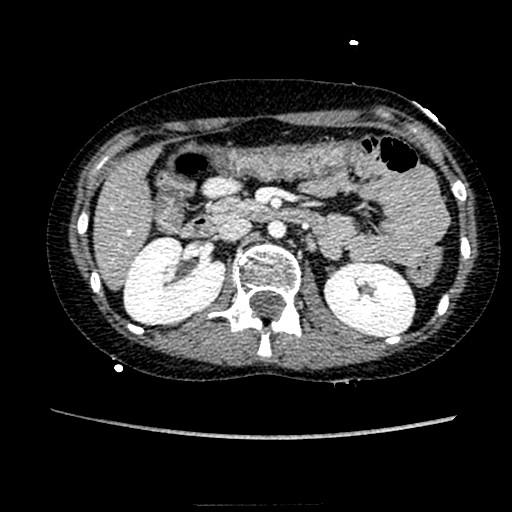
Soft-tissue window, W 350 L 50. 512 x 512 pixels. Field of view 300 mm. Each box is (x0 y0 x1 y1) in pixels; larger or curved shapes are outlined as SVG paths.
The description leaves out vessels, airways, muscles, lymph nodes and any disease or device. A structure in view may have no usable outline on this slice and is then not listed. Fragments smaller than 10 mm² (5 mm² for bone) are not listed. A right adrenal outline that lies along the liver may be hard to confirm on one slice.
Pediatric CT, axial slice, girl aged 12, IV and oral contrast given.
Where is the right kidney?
Outline M165 237L175 238L193 256L221 262L225 267L224 278L213 301L184 320L171 324H146L132 317L126 309V278L139 252L150 242Z.
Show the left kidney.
Outline M352 263L383 265L407 282L414 296L415 311L405 329L389 337L375 336L354 329L335 315L325 299L324 288L332 275Z.
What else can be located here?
Vertebral canal: (251 291 282 315)
Liver: outline M159 146L162 148L145 176L151 196L149 229L123 281L114 290L106 284L93 248L92 230L98 198L108 174L115 167L140 152Z
Duodenum: outline M258 205L272 209H310L322 215L324 222L321 226L312 230L305 222L286 220H267L261 222L250 219L233 218L223 223L219 229L209 237H186L181 234L183 226L201 214H224Z
Small bowel: (177 154 205 176); (202 177 242 196); outline M369 134L399 137L417 151L419 161L434 170L450 217L443 236L407 265L392 261L354 260L347 249L336 260L326 258L313 233L324 225L328 215H346L359 228L374 233L382 229L380 223L385 218L382 207L375 200L349 191L320 197L296 189L302 181L324 178L352 167L359 160L362 139Z
Large bowel: outline M352 138L360 141L356 161L348 167L313 178L262 181L248 176L223 175L208 170L204 155L181 154L175 159V170L194 179L195 189L187 200L183 222L176 234L163 233L156 227L159 187L154 180L158 172L168 166L171 155L188 142L252 148Z; (406 246 443 286)
Bone: (78 215 87 232); (91 274 99 290); (129 325 141 333); outline M265 244L282 248L297 262L299 286L293 296V306L299 323L298 335L273 328L272 324L280 318L286 301L281 294L270 289L254 292L248 302L251 314L261 323L259 327H246L235 331L225 316L210 315L224 312L234 304L238 290L233 270L238 255Z; (259 336 270 355); (388 336 398 343); (438 297 447 313); (453 182 465 199); (461 239 469 256)
Body surface (skin): outline M228 78H303L384 88L408 98L463 147L479 169L491 196L501 252L497 280L487 306L475 324L448 351L410 373L371 381L317 383L268 374L226 381H175L151 377L120 364L78 330L60 304L46 257L50 207L68 165L105 124L125 110L177 88Z